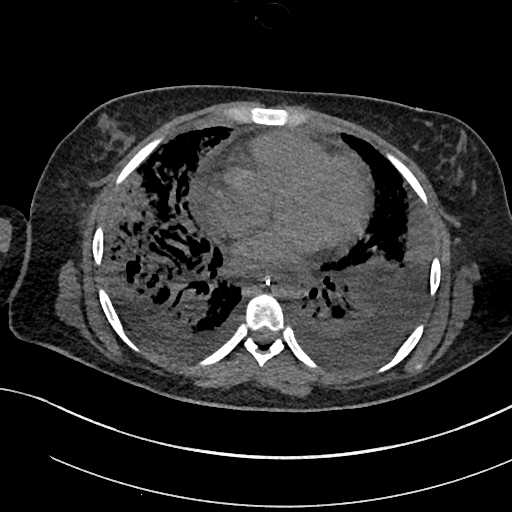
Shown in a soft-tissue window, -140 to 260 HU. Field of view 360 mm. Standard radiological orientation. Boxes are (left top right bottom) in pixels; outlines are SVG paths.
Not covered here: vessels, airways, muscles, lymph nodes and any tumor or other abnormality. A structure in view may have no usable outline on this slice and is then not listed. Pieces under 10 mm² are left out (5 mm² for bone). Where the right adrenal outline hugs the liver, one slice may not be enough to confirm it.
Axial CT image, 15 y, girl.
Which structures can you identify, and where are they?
| Structure | Location |
|---|---|
| Spinal canal | (253 326 275 344) |
| Right lung | outline M145 165L151 168L159 181L167 188L168 208L165 211H160L156 206L160 199L158 193L156 191H149L146 188V178L143 169Z; outline M218 126L225 128L228 132V135L226 137L220 138L216 142L212 141L214 137L213 135L209 137H202L195 149L196 159L191 164L184 162L175 170L171 167L163 165L156 158V155H160L162 153L164 146L174 140L177 136L186 134L192 130H203L205 128H215Z; outline M222 286L230 289L232 287L237 288L239 290L240 296L239 300L229 311L227 316L219 324H214L210 327L202 325L201 322L209 316L208 311L211 306L209 301L212 298L213 292Z |
| Left lung | outline M344 135L352 136L372 146L388 161L401 178V187L405 193L403 203L406 205L403 210L405 221L396 240L403 253L399 259L390 255L377 244L370 245L364 250L363 254L366 257L362 261H355L350 257V251L356 245L366 244L373 235L369 231V226L380 205L378 198L381 192L370 165L343 139Z |
| Heart | outline M246 126H283L319 132L347 146L366 164L374 186L371 214L362 235L347 253L312 270L288 271L269 267L236 276L223 274L224 256L220 247L200 229L192 215L190 188L202 159L238 127Z |
| Esophagus | (257 270 278 290) |
| Right breast | (94 112 136 160) |
| Left breast | outline M465 130H468L464 156L465 179L461 184L455 187H450L443 183L438 177L435 168L436 160L438 156L448 154L453 149L458 134Z; (469 179 478 195) |
| Skeleton | (92 229 103 263); outline M101 290L109 298L111 305L119 320L123 333L136 349H134L124 341L110 323L100 301Z; outline M156 140L159 141L152 150L121 181L118 182V176L132 158L141 149Z; outline M243 324L246 330L245 335L223 357L213 363H201L229 341L239 327Z; (226 107 305 125); outline M248 338L251 339L258 350L263 352L269 351L270 347L278 339L281 341L283 347L278 353L266 360L262 365H260L244 344Z; (246 295 282 329); outline M288 327L293 332V336L296 343L313 362L315 365L314 366L306 364L299 359L293 352L284 337V331Z; outline M420 326L422 327L421 335L409 352L397 363L381 371L380 369L388 364L394 358L407 339Z; outline M389 155L399 161L410 171L423 190L426 198L425 201L421 198L402 173L390 160L388 157Z; (416 364 421 368); (430 259 440 293) |
| Outer skin contour | outline M188 84L367 96L440 112L466 124L491 151L510 200V338L466 369L406 397L369 407L304 413L244 411L179 401L121 381L21 339L11 329L8 317L0 307L1 204L21 211L28 207L58 144L95 108L126 94Z |